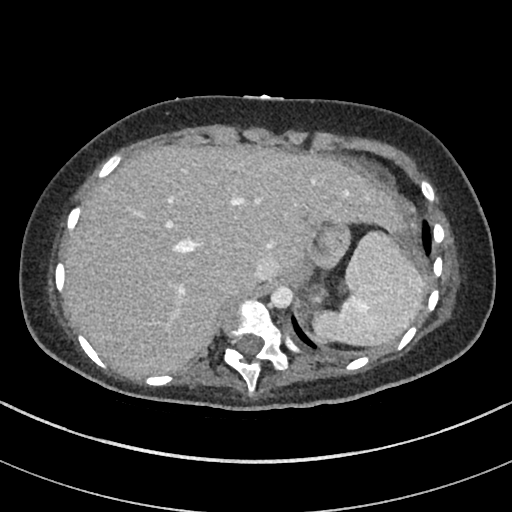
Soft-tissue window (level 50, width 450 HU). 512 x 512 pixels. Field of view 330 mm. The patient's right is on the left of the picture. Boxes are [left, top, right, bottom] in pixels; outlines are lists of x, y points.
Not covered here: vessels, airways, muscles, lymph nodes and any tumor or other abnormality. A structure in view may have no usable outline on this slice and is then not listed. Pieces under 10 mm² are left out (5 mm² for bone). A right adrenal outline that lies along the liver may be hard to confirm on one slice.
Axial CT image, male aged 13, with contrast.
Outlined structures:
The liver is at outline 169,147 267,150 334,160 355,171 389,201 403,221 407,234 402,235 371,222 324,219 309,234 305,259 300,265 285,269 268,257 254,267 257,283 221,303 205,343 193,357 162,372 139,373 125,369 103,356 72,319 65,291 66,252 93,192 134,158. Vertebral canal at outline 246,333 254,334 258,336 261,340 261,347 258,351 253,354 241,353 236,348 237,339 241,335. Left lung: [295, 323, 307, 341]; [422, 224, 430, 251]. Stomach: outline 326,220 337,220 341,222 349,232 349,243 345,252 340,259 330,267 322,267 316,264 310,258 308,253 308,242 312,232 320,223. Left adrenal: [309, 334, 326, 343]. The spleen is at outline 373,230 385,234 417,270 422,282 419,305 406,326 388,341 352,344 325,338 314,330 312,319 324,311 344,314 355,305 356,299 348,286 346,271 359,242. The heart is at outline 359,158 370,159 384,166 393,175 393,184 391,186 384,185 374,181 357,170 352,164 354,160. The bone is at [56, 264, 64, 290]; [67, 208, 80, 228]; outline 80,336 83,337 91,346 104,366 97,364 85,352 78,338; [99, 156, 119, 177]; [146, 375, 171, 385]; outline 227,349 235,350 239,353 242,356 239,359 240,362 248,365 253,363 256,363 258,365 259,371 255,379 255,384 252,391 250,391 248,388 248,384 242,374 225,360 225,354; outline 247,301 258,302 267,310 271,323 280,334 278,348 286,357 287,366 285,368 279,369 270,359 257,357 265,343 261,336 252,332 237,335 233,333 237,331 242,324 243,316 241,313 241,306; [286, 339, 297, 350]; [347, 357, 367, 369]; [398, 327, 415, 349]; [422, 182, 433, 200]; [428, 290, 438, 310]; [433, 258, 441, 275]; [434, 224, 444, 242]. The body surface (skin) is at outline 212,95 358,102 401,114 428,130 466,175 491,234 495,261 493,304 481,333 472,345 459,357 428,375 354,401 247,413 121,395 85,379 47,354 28,329 19,288 24,232 40,195 74,154 120,119 159,102.